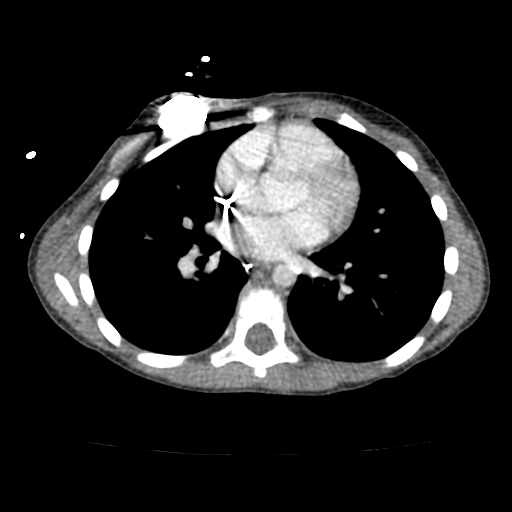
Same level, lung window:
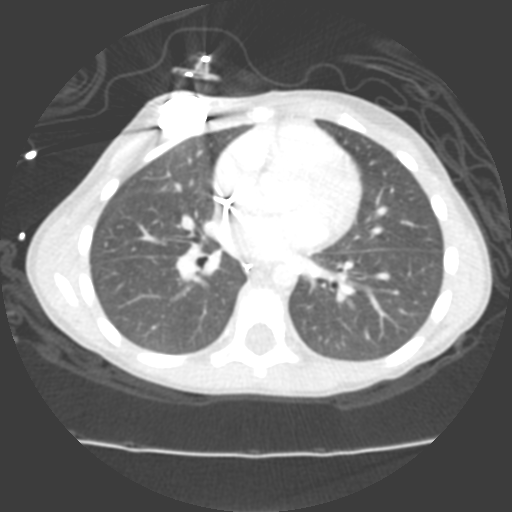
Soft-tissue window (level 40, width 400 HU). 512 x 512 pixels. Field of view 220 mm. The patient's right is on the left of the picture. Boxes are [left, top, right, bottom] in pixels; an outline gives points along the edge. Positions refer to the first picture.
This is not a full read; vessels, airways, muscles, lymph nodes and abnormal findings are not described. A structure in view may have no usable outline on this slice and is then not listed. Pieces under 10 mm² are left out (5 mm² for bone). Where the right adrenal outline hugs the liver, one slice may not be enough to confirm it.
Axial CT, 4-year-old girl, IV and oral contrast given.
On this slice:
Spinal canal at [244, 324, 274, 353]. Right lung: outline 239,126 246,128 223,148 213,167 213,212 201,225 201,238 214,240 216,247 205,253 200,243 192,241 175,262 175,269 183,281 203,284 203,278 220,267 223,254 235,259 246,279 237,292 233,310 217,338 196,351 164,353 142,347 116,328 96,294 90,271 90,248 96,223 120,185 141,168 191,138 with a hole 184,214 197,225 193,236 177,226. Left lung: outline 317,118 334,120 389,148 425,188 444,233 444,282 427,322 397,350 371,362 339,362 316,355 301,342 286,312 290,288 298,275 310,268 310,255 347,226 358,198 358,182 348,158 315,125. The heart is at outline 270,122 307,123 323,132 352,165 359,195 349,224 331,242 287,257 238,257 225,249 214,225 216,169 228,146 257,126. Esophagus: [243, 260, 272, 270]. Bones: [54, 273, 77, 305]; [78, 226, 91, 254]; [79, 274, 93, 304]; [98, 318, 120, 345]; [101, 179, 117, 199]; [138, 353, 184, 367]; [145, 144, 169, 160]; outline 258,290 271,291 278,298 284,325 283,342 297,359 293,362 283,361 267,367 262,377 255,374 255,369 252,366 237,360 215,366 211,362 211,357 232,342 240,317 239,311 242,301 with a hole 258,321 264,322 271,328 278,342 272,350 260,356 251,352 243,344 248,328; [253, 108, 271, 121]; [339, 114, 364, 131]; [386, 337, 423, 365]; [397, 151, 417, 170]; [431, 195, 446, 219]; [432, 291, 451, 321]; [444, 247, 458, 273]. Skin surface: outline 292,91 335,93 369,103 406,125 434,155 480,233 489,266 489,290 485,303 475,320 458,337 438,353 400,373 346,391 322,395 212,393 181,389 137,375 77,341 51,318 40,302 29,275 28,256 32,241 49,216 150,104 161,97 182,92 216,99 236,99.